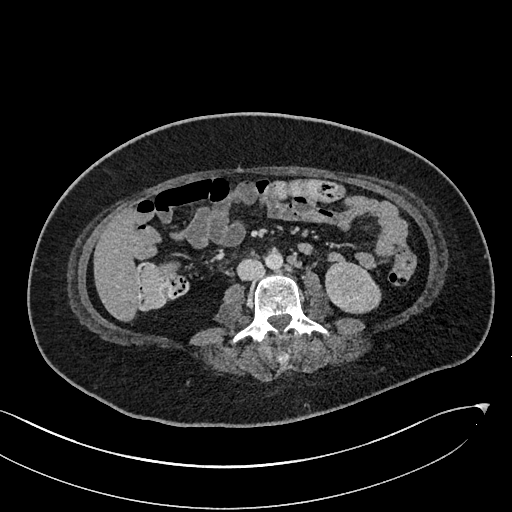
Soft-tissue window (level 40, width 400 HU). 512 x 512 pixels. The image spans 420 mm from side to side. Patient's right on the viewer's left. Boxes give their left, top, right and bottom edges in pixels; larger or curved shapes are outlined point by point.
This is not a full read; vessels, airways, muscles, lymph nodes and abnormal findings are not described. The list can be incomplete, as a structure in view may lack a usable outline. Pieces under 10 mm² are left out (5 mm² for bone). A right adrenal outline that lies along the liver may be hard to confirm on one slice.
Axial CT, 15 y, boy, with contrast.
Anatomy:
| Structure | Location |
|---|---|
| Liver | outline (129, 209) (133, 210) (132, 260) (139, 286) (137, 307) (133, 317) (128, 321) (121, 321) (106, 309) (99, 297) (94, 279) (93, 262) (96, 245) (109, 222) (122, 210); 25.5 cm² |
| Small intestine | outline (216, 176) (227, 178) (232, 189) (240, 180) (268, 178) (267, 190) (277, 199) (304, 196) (318, 206) (334, 211) (346, 210) (344, 198) (350, 195) (388, 200) (397, 207) (399, 216) (407, 220) (407, 237) (390, 256) (376, 255) (377, 266) (368, 270) (358, 262) (354, 252) (375, 248) (381, 229) (376, 216) (358, 215) (344, 231) (331, 223) (270, 218) (263, 202) (258, 199) (252, 205) (240, 202) (230, 207) (228, 220) (231, 222) (236, 218) (245, 224) (245, 236) (240, 243) (222, 247) (209, 240) (203, 248) (195, 249) (187, 241) (184, 228) (200, 206) (211, 204) (201, 200) (174, 208) (169, 224) (162, 224) (156, 216) (148, 221) (162, 240) (155, 245) (157, 253) (154, 257) (135, 259) (133, 230) (136, 204) (152, 198) (163, 189); left=166, top=259, right=181, bottom=270; left=297, top=242, right=313, bottom=254; left=327, top=250, right=344, bottom=261; 73.0 cm² |
| Large intestine | left=137, top=262, right=189, bottom=310; left=168, top=231, right=184, bottom=240; left=269, top=179, right=346, bottom=202; left=388, top=244, right=417, bottom=286; 28.6 cm² |
| Left kidney | left=325, top=262, right=380, bottom=313; 14.8 cm² |
| Bones | outline (272, 276) (289, 278) (295, 283) (303, 314) (319, 324) (325, 332) (312, 330) (309, 333) (300, 333) (291, 327) (285, 330) (292, 317) (288, 313) (277, 312) (270, 315) (267, 319) (268, 323) (276, 331) (268, 330) (261, 340) (254, 339) (249, 334) (234, 340) (235, 336) (254, 320) (254, 294) (258, 284) (263, 279) |
| Skin surface | outline (232, 112) (290, 114) (358, 128) (414, 151) (444, 173) (471, 208) (483, 234) (493, 271) (493, 314) (487, 334) (475, 353) (462, 363) (341, 409) (289, 423) (258, 427) (177, 427) (139, 419) (110, 407) (59, 375) (38, 348) (27, 303) (32, 257) (55, 204) (88, 167) (123, 143) (180, 120) |